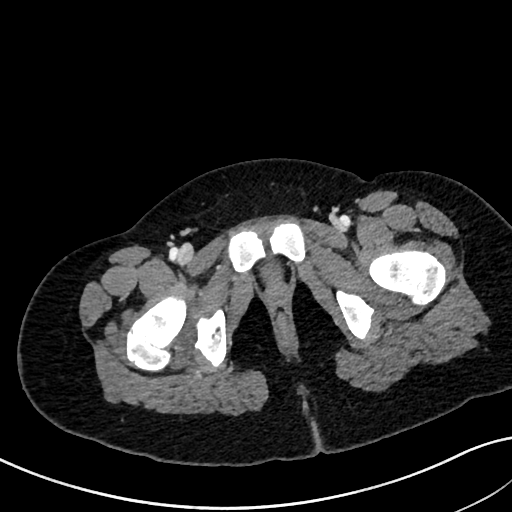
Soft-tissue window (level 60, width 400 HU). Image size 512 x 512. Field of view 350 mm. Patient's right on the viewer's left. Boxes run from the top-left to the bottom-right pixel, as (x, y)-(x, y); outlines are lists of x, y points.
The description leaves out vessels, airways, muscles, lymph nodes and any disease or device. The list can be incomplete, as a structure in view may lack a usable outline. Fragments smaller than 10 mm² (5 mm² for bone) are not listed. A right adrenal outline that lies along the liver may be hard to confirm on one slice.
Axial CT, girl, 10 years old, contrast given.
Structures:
Urinary bladder: outline (268, 257) (276, 257) (279, 259) (283, 266) (285, 274) (284, 277) (281, 281) (277, 283) (266, 283) (260, 275) (260, 264) (265, 258); 2.6 cm². Rectum at (276, 312)-(287, 330). Right proximal femur at outline (169, 297) (181, 298) (186, 308) (183, 325) (164, 348) (170, 354) (170, 359) (164, 367) (158, 370) (140, 367) (130, 361) (126, 355) (128, 331) (138, 318) (160, 301); 13.8 cm². The left proximal femur is at outline (404, 251) (419, 251) (430, 254) (445, 269) (445, 281) (441, 290) (433, 300) (424, 305) (413, 301) (404, 291) (379, 285) (370, 276) (369, 266) (374, 259) (385, 254); 13.8 cm². Other bones: outline (218, 310) (221, 310) (223, 312) (225, 318) (226, 352) (222, 361) (215, 366) (195, 346) (195, 343) (197, 341) (197, 324) (199, 320) (201, 318) (209, 319); outline (243, 231) (252, 231) (257, 235) (257, 237) (261, 240) (261, 244) (265, 254) (262, 257) (259, 257) (248, 269) (240, 272) (237, 271) (233, 266) (229, 256) (229, 245) (231, 238); outline (286, 223) (295, 224) (300, 229) (304, 245) (304, 257) (300, 261) (295, 261) (281, 252) (275, 253) (272, 250) (269, 239) (274, 229) (277, 226); outline (338, 291) (358, 296) (373, 310) (370, 317) (370, 326) (363, 338) (359, 338) (354, 335) (348, 327) (336, 298) (336, 294). Skin surface: outline (264, 158) (307, 160) (364, 178) (404, 170) (439, 174) (468, 187) (510, 221) (511, 388) (474, 399) (425, 425) (362, 449) (238, 469) (158, 463) (64, 431) (42, 416) (24, 391) (16, 354) (26, 309) (50, 269) (74, 250) (128, 229) (190, 180) (223, 166).